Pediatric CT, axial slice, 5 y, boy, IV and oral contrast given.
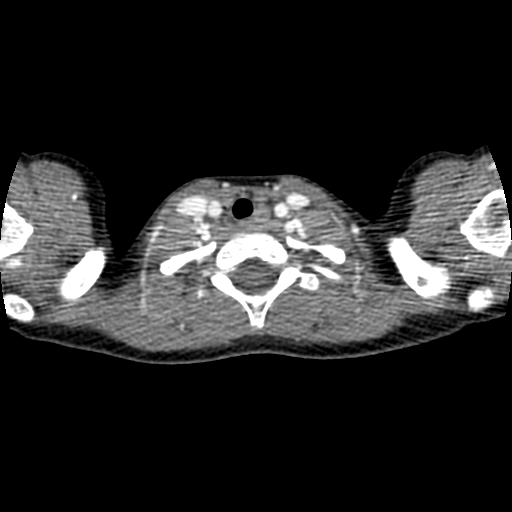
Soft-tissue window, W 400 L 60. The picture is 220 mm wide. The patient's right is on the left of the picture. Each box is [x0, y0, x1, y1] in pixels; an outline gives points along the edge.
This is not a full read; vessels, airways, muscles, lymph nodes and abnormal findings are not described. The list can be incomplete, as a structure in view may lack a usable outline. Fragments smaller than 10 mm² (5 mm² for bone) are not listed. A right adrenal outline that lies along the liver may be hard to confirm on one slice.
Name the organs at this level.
Spinal canal and esophagus.
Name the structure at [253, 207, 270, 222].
Esophagus.
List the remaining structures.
Spinal canal: [235, 261, 276, 293]
Skeleton: outline 6,204 14,209 20,217 31,225 33,230 20,250 11,253 1,259 0,246 1,240 3,238 4,209; [5, 295, 33, 320]; [7, 259, 20, 267]; outline 99,249 103,253 102,254 104,257 104,261 101,271 95,281 79,297 75,299 66,298 61,293 61,285 68,272 83,258 87,252 90,250; outline 213,241 215,242 215,248 208,255 205,255 199,261 197,259 187,261 169,275 162,273 160,270 160,265 172,256 195,250 198,247 205,246; outline 240,234 268,235 276,240 287,254 285,261 279,264 271,263 256,255 247,257 234,265 233,269 227,271 225,275 231,284 243,294 247,296 265,295 277,283 280,274 287,267 299,266 300,272 313,274 318,281 315,289 309,289 300,285 302,278 298,276 272,301 265,312 261,327 252,325 244,307 235,298 218,289 211,279 220,270 216,264 218,253 226,243; outline 287,236 300,242 303,242 309,246 330,244 334,247 341,249 344,253 345,258 341,263 336,263 317,249 312,247 309,247 307,249 303,247 292,247 288,245 286,241; [313, 266, 339, 279]; outline 395,238 403,238 415,254 432,267 444,268 448,277 448,287 445,287 443,291 436,295 428,297 424,297 417,293 405,281 391,255 389,248 392,240; [460, 189, 510, 256]; [469, 289, 492, 309]
Outer skin contour: outline 442,151 477,151 491,160 510,204 507,211 511,228 510,303 495,317 445,337 353,358 312,359 252,354 198,363 152,364 31,339 15,329 1,306 1,204 17,167 30,155 57,153 87,166 103,188 113,234 119,240 126,240 170,193 187,182 210,176 300,176 321,185 360,210 376,212 386,203 409,165 422,156